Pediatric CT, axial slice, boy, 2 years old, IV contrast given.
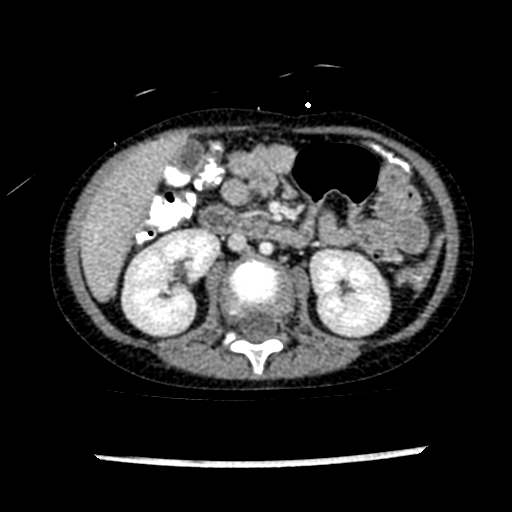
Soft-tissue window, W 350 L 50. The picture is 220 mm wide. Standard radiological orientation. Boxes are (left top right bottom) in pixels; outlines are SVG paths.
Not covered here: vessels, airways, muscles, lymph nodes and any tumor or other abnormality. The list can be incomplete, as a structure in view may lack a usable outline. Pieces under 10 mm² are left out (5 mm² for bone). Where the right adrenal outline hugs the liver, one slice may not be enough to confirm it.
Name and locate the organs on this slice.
[{"structure": "liver", "location": ["outline M182 130L187 131V137L166 162L153 188L149 207L131 234L134 243L125 256L113 291L102 302L90 290L81 258L82 230L90 204L106 179L125 159L160 138Z"]},
{"structure": "right kidney", "location": ["outline M196 227L211 230L220 242V251L207 273L189 287L196 304L193 321L178 335L168 338L150 336L133 326L122 311L120 293L126 268L138 252L162 234Z"]},
{"structure": "large intestine", "location": ["outline M214 138L225 139L222 158L226 173L221 184L213 189H205L201 193L193 213L186 221L160 233L150 241L138 244L133 234L150 209L155 188L167 165L173 163L184 174H194L205 161L208 141Z", "outline M363 139H372L394 151L409 163L413 172L411 175L397 165L383 161L375 189L358 216L364 239L397 250L403 257L400 264L376 262L370 257L349 227L348 198L336 189L327 192L317 210L314 236L309 238L300 233L308 201L290 172L300 148L322 141L356 143Z", "outline M439 230L444 231L443 241L432 271L422 291L417 293L407 285L398 287L394 282L393 274L396 271L412 263L424 261L427 257L432 238L434 234Z"]},
{"structure": "gallbladder", "location": ["(173 138 204 173)"]},
{"structure": "duodenum", "location": ["outline M217 203L226 206L241 218L255 219L266 224L290 228L304 238L307 243L301 247H297L276 237L268 236L252 238L244 233L236 231H228L225 234L217 233L211 228L203 226L198 220L200 210Z"]},
{"structure": "small intestine", "location": ["outline M261 141L267 146L274 143L283 144L294 150L287 173L279 172L276 174L278 184L273 189V194L270 192L267 197H264L254 191L248 202L241 206L233 205L220 193V187L229 174L227 168L229 161L225 155L240 149L248 153Z", "(318 210 356 247)", "outline M384 163L394 166L408 176L410 184L421 198L422 205L415 214L423 220L430 233L427 247L421 253L411 254L398 247L368 240L364 236L360 221L363 218L373 217L374 209L369 206L374 205L376 203L374 198H378L382 193L378 183Z"]},
{"structure": "left kidney", "location": ["outline M321 248L358 252L381 275L389 292L390 313L373 332L360 337L346 336L322 322L316 309L318 295L313 290L309 268L313 254Z"]},
{"structure": "skeleton", "location": ["(227 336 233 341)", "(230 262 276 301)", "outline M269 339L278 340L282 344V347L280 350L273 351L266 356L262 364V369L260 373H257L254 370V366L251 360L244 353L237 352L231 349V345L238 340H243L251 344H261Z"]},
{"structure": "outer skin contour", "location": ["outline M210 107L255 108L284 113L346 111L361 114L408 136L446 167L458 184L471 217L473 263L459 308L424 350L387 373L347 385L290 391L211 392L169 387L136 377L105 359L75 332L56 301L49 267L52 230L66 195L86 168L121 140L172 116Z"]}]